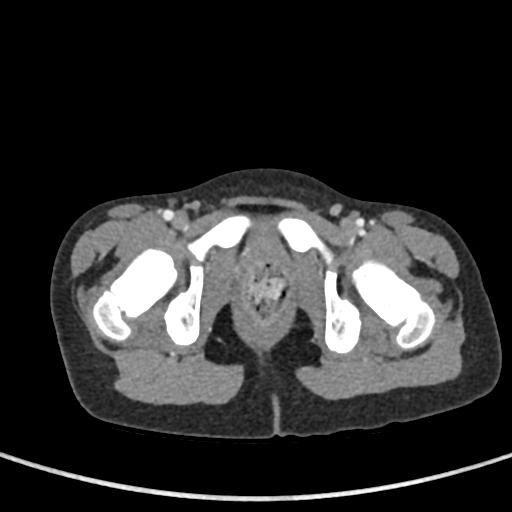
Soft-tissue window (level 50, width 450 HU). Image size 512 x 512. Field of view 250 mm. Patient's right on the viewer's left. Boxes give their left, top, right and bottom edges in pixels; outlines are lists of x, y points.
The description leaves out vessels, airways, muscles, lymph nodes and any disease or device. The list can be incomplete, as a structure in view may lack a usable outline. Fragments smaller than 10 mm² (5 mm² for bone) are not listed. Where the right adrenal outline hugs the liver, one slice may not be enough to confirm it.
Axial CT image, 5-year-old girl, with contrast.
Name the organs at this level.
Right proximal femur, rectum, urinary bladder and left proximal femur.
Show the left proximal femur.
Outline (369, 260) (386, 266) (412, 287) (420, 299) (430, 307) (434, 317) (432, 329) (426, 338) (415, 345) (407, 348) (400, 345) (396, 340) (405, 322) (402, 321) (397, 325) (388, 323) (369, 306) (356, 287) (352, 273).
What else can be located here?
- Right proximal femur: outline (150, 249) (165, 252) (171, 257) (176, 273) (175, 279) (155, 302) (138, 315) (128, 316) (122, 309) (120, 318) (130, 328) (130, 333) (124, 339) (110, 337) (97, 324) (94, 307) (133, 261) (141, 253)
- Rectum: outline (261, 259) (274, 259) (283, 264) (288, 270) (292, 281) (291, 293) (287, 304) (278, 318) (268, 325) (257, 323) (246, 313) (240, 293) (244, 273) (253, 263)
- Urinary bladder: left=252, top=215, right=275, bottom=235
- Other bones: outline (193, 265) (200, 266) (203, 273) (199, 304) (199, 332) (193, 342) (187, 345) (181, 345) (177, 344) (169, 335) (164, 315) (171, 301) (189, 288) (191, 282) (190, 267); outline (235, 216) (243, 216) (249, 221) (249, 225) (241, 235) (239, 240) (230, 247) (222, 247) (214, 244) (206, 251) (203, 259) (199, 260) (189, 249) (188, 245) (198, 240) (225, 219); outline (285, 218) (293, 218) (304, 221) (312, 229) (322, 243) (325, 250) (331, 257) (330, 261) (328, 262) (324, 254) (317, 247) (314, 246) (302, 252) (293, 249) (278, 227) (279, 223); outline (328, 271) (336, 274) (335, 290) (338, 297) (347, 300) (356, 308) (359, 314) (360, 329) (358, 339) (349, 351) (343, 353) (331, 350) (325, 341) (326, 301) (324, 283)
- Skin surface: outline (253, 168) (299, 172) (349, 196) (413, 206) (448, 223) (462, 238) (478, 266) (495, 318) (501, 366) (492, 388) (467, 405) (430, 417) (373, 429) (305, 437) (187, 437) (123, 427) (90, 414) (70, 385) (51, 314) (52, 269) (64, 236) (80, 216) (104, 202) (180, 190) (222, 174)